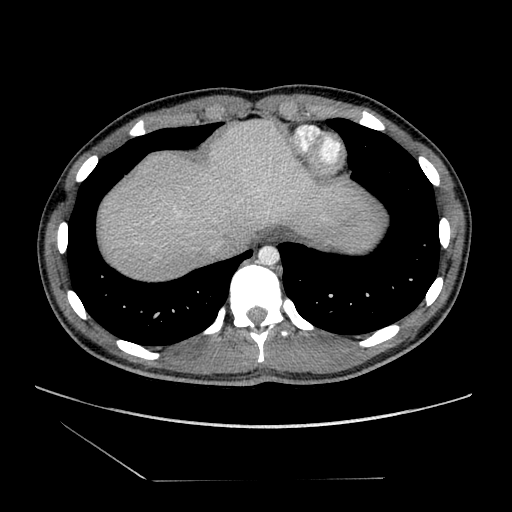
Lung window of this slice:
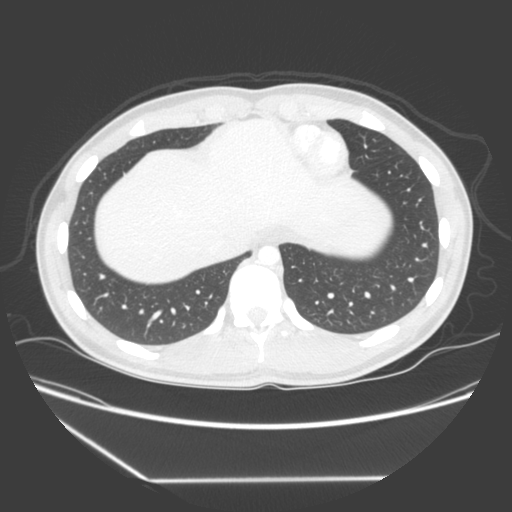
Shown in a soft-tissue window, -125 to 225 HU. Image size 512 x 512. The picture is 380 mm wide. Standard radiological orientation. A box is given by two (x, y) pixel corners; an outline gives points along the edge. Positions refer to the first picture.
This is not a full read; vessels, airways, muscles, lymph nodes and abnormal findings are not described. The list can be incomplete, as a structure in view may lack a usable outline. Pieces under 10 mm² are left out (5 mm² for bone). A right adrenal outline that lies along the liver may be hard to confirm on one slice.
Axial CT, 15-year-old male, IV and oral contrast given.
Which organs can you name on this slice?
Spinal canal, right lung, left lung, heart, esophagus, liver and spleen.
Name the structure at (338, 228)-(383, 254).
Spleen.
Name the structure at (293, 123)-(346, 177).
Heart.
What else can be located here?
Spinal canal: (247, 306)-(266, 323)
Right lung: outline (207, 124) (215, 127) (202, 141) (185, 149) (149, 151) (104, 193) (95, 210) (95, 246) (107, 266) (129, 280) (144, 284) (171, 282) (200, 268) (245, 253) (248, 255) (232, 273) (227, 296) (204, 329) (184, 339) (160, 345) (123, 339) (88, 312) (72, 284) (68, 263) (68, 225) (78, 191) (98, 163) (129, 140) (166, 128) with a hole (158, 310) (161, 313) (153, 320) (151, 316); 77.4 cm²
Left lung: outline (335, 118) (380, 132) (399, 145) (429, 181) (437, 212) (437, 271) (425, 294) (402, 317) (363, 333) (336, 333) (304, 318) (284, 288) (284, 267) (278, 248) (290, 242) (323, 254) (366, 258) (382, 245) (390, 231) (392, 216) (385, 203) (352, 176) (346, 144) (328, 124); 96.5 cm²
Esophagus: (262, 233)-(278, 244)
Liver: outline (260, 118) (273, 122) (290, 149) (321, 186) (349, 185) (370, 194) (384, 207) (389, 221) (366, 223) (326, 245) (279, 225) (256, 238) (244, 251) (196, 267) (168, 281) (134, 279) (106, 261) (100, 245) (99, 220) (103, 199) (109, 191) (129, 177) (144, 159) (157, 152) (176, 152) (204, 165) (208, 162) (210, 141) (235, 124); 144.5 cm²
Bones: (57, 223)-(67, 252); outline (69, 291) (72, 291) (81, 302) (85, 313) (84, 318) (80, 317) (71, 306) (67, 296); outline (92, 156) (95, 156) (97, 158) (95, 166) (82, 180) (78, 181) (76, 179) (76, 176) (79, 169) (85, 161); outline (119, 340) (136, 344) (149, 352) (158, 355) (154, 359) (146, 359) (132, 355) (125, 352) (118, 346) (117, 342); (130, 121)-(144, 135); outline (222, 309) (224, 310) (224, 313) (220, 328) (215, 332) (206, 333) (206, 330) (216, 321) (219, 312); (230, 265)-(282, 327); outline (252, 332) (258, 335) (262, 332) (267, 332) (263, 344) (263, 360) (260, 362) (258, 361) (258, 345) (250, 335); outline (287, 299) (293, 304) (295, 311) (312, 326) (311, 329) (302, 329) (292, 322) (284, 309) (284, 302); outline (365, 111) (376, 118) (382, 124) (383, 129) (375, 129) (362, 124) (360, 120) (363, 116) (362, 113); outline (391, 325) (396, 325) (398, 327) (398, 330) (390, 338) (372, 346) (364, 346) (360, 343) (371, 337) (377, 331); outline (420, 157) (425, 158) (435, 168) (439, 176) (439, 183) (437, 185) (432, 183) (423, 171) (419, 162); outline (437, 278) (441, 278) (442, 287) (437, 297) (428, 305) (426, 301) (426, 294); (439, 218)-(450, 247)
Skin surface: outline (290, 84) (340, 88) (372, 98) (413, 125) (448, 160) (467, 198) (471, 239) (461, 286) (446, 316) (427, 338) (396, 359) (357, 377) (319, 385) (268, 383) (237, 389) (183, 385) (138, 377) (93, 357) (67, 333) (56, 317) (44, 291) (38, 265) (40, 219) (67, 164) (104, 127) (146, 102) (206, 88) (263, 90)